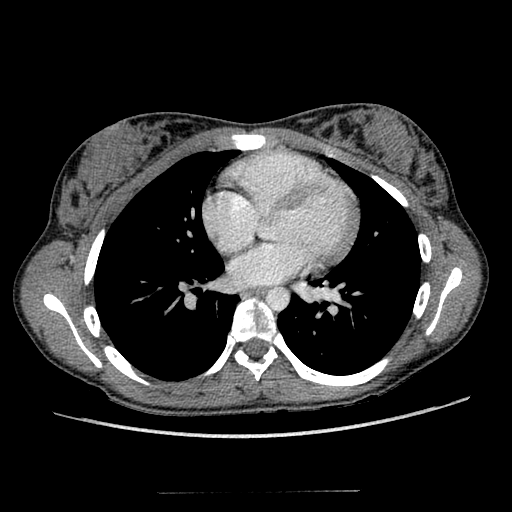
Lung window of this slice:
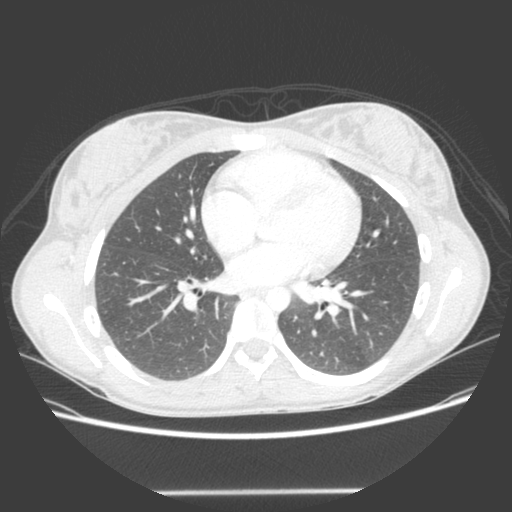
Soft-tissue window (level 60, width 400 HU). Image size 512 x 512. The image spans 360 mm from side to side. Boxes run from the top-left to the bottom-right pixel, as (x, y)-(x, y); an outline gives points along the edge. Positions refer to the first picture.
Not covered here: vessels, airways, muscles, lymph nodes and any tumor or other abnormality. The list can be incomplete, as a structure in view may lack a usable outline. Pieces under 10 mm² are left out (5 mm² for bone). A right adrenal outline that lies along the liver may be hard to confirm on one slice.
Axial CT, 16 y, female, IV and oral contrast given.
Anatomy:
[{"structure": "spinal canal", "location": ["outline (254, 338) (261, 339) (267, 347) (266, 352) (256, 357) (247, 353) (245, 349) (247, 342)"]},
{"structure": "right lung", "location": ["outline (221, 152) (230, 156) (208, 180) (199, 207) (192, 205) (183, 220) (200, 222) (222, 269) (213, 277) (198, 279) (189, 275) (180, 279) (176, 295) (162, 314) (166, 316) (178, 305) (195, 312) (200, 298) (206, 293) (213, 293) (215, 310) (220, 306) (224, 309) (228, 328) (223, 346) (210, 365) (181, 378) (161, 377) (145, 371) (126, 357) (102, 323) (96, 298) (98, 260) (112, 226) (148, 185) (190, 156) with a hole (187, 229) (192, 231) (192, 238) (186, 236) with a hole (161, 285) (163, 288) (149, 298) (130, 303) (133, 298)"], "area": "96.9 cm²"},
{"structure": "left lung", "location": ["outline (336, 163) (372, 180) (402, 208) (415, 232) (419, 253) (417, 290) (401, 332) (378, 359) (350, 373) (327, 372) (306, 363) (289, 347) (278, 324) (282, 312) (300, 303) (314, 305) (316, 319) (325, 314) (334, 319) (344, 308) (351, 313) (353, 305) (349, 298) (363, 293) (358, 289) (349, 291) (345, 281) (330, 277) (352, 250) (362, 220) (360, 197) (338, 171)"], "area": "70.0 cm²"},
{"structure": "heart", "location": ["outline (278, 147) (308, 152) (330, 166) (358, 200) (359, 228) (347, 254) (319, 275) (275, 285) (244, 285) (227, 269) (206, 232) (202, 216) (203, 195) (214, 174) (228, 161) (248, 152)"], "area": "85.0 cm²"},
{"structure": "esophagus", "location": ["(257, 287)-(267, 296)"]},
{"structure": "right breast", "location": ["outline (159, 112) (210, 118) (222, 125) (187, 137) (119, 187) (105, 201) (85, 231) (67, 234) (51, 227) (49, 214) (54, 185) (76, 148) (114, 122)"], "area": "44.4 cm²"},
{"structure": "left breast", "location": ["outline (364, 103) (378, 104) (399, 112) (433, 143) (443, 159) (453, 192) (455, 209) (450, 219) (439, 222) (432, 218) (402, 177) (328, 142) (275, 123) (281, 118) (316, 108)"], "area": "42.3 cm²"},
{"structure": "bones", "location": ["outline (48, 293) (55, 296) (61, 302) (76, 329) (82, 343) (100, 361) (100, 367) (97, 367) (80, 347) (67, 320) (59, 312) (51, 310) (45, 305) (43, 302) (43, 297)", "outline (89, 307) (92, 307) (95, 310) (99, 321) (99, 332) (96, 336) (88, 329) (84, 321) (84, 311)", "outline (102, 231) (104, 235) (97, 255) (95, 268) (92, 276) (86, 283) (84, 281) (84, 270) (87, 258) (94, 240)", "outline (108, 346) (114, 348) (126, 360) (132, 371) (146, 383) (139, 382) (122, 373) (108, 359) (105, 353) (105, 349)", "outline (252, 298) (255, 298) (257, 301) (252, 303) (250, 307) (243, 312) (240, 324) (241, 330) (245, 334) (252, 335) (244, 341) (236, 341) (231, 347) (229, 355) (223, 365) (217, 371) (208, 373) (208, 371) (217, 361) (226, 347) (228, 337) (232, 331) (234, 314) (238, 305) (243, 301)", "outline (239, 134) (261, 135) (264, 137) (265, 142) (260, 147) (255, 149) (239, 149) (236, 147) (236, 141) (232, 138) (233, 135)", "outline (271, 347) (274, 349) (277, 357) (275, 357) (272, 360) (257, 380) (254, 374) (248, 368) (238, 363) (235, 358) (236, 352) (241, 350) (248, 357) (247, 360) (250, 363) (262, 364) (265, 361) (263, 356) (268, 352)", "outline (278, 334) (280, 334) (289, 350) (303, 364) (323, 374) (331, 376) (348, 376) (362, 372) (382, 360) (385, 360) (386, 363) (379, 373) (360, 384) (351, 386) (329, 386) (320, 384) (308, 379) (304, 379) (298, 374) (285, 354) (273, 342) (274, 338)", "outline (372, 176) (377, 176) (397, 189) (405, 198) (407, 204) (403, 205) (400, 203)", "outline (425, 283) (429, 285) (430, 293) (426, 306) (422, 314) (418, 317) (414, 312) (414, 304) (419, 289)", "outline (421, 234) (423, 234) (428, 239) (430, 244) (431, 256) (428, 261) (425, 261) (420, 253) (418, 237)", "outline (456, 267) (459, 268) (461, 271) (462, 277) (460, 282) (454, 288) (452, 288) (444, 298) (442, 308) (439, 313) (439, 317) (435, 324) (435, 327) (429, 334) (427, 334) (426, 330) (434, 319) (437, 312) (441, 293) (445, 287) (445, 284) (451, 271)"]},
{"structure": "skin surface", "location": ["outline (351, 103) (392, 108) (411, 119) (430, 138) (445, 162) (459, 208) (485, 254) (488, 280) (483, 302) (466, 334) (449, 351) (394, 388) (351, 405) (309, 411) (193, 416) (156, 415) (120, 405) (62, 371) (39, 351) (14, 308) (14, 280) (46, 225) (60, 171) (87, 138) (124, 118) (150, 112) (183, 112) (255, 123) (322, 106)"]}]